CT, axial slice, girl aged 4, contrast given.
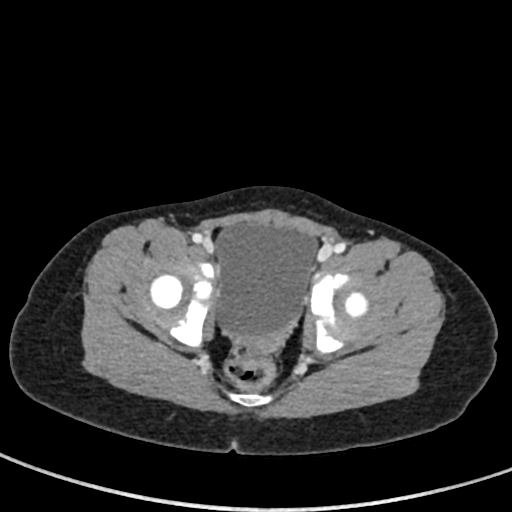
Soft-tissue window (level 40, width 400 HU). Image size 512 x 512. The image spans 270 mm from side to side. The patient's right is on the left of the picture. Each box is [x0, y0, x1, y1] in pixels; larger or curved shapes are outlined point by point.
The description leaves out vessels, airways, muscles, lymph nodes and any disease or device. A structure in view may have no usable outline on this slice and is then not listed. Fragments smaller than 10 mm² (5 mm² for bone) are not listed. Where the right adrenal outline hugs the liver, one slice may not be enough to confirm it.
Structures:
Urinary bladder: outline 239,223 302,232 316,244 298,310 283,327 269,333 239,335 225,330 218,321 217,306 223,278 217,243 225,228; 25.3 cm²
Rectum: [225, 353, 275, 393]; 4.5 cm²
Uterus and cervix: [257, 333, 281, 352]; 1.0 cm²
Right femoral head: [149, 273, 182, 309]; 2.8 cm²
Left femoral head: [345, 291, 367, 316]; 1.3 cm²
Other bones: outline 204,280 209,283 211,289 209,294 200,300 200,302 206,308 205,316 201,327 201,339 196,345 189,345 176,338 171,333 171,331 186,317 189,305 196,298 194,286 198,282; [202, 264, 213, 277]; [232, 395, 268, 405]; outline 338,274 345,276 346,279 333,291 332,294 331,306 334,320 331,323 325,322 323,327 329,336 340,343 340,346 332,351 322,351 318,348 317,345 317,324 321,318 312,310 312,290 314,286 326,276 335,276
Skin surface: outline 262,185 304,190 394,226 448,256 473,280 495,319 496,359 489,379 459,417 423,437 332,455 288,458 205,455 145,445 96,431 44,409 21,389 10,366 12,327 40,272 74,235 111,214